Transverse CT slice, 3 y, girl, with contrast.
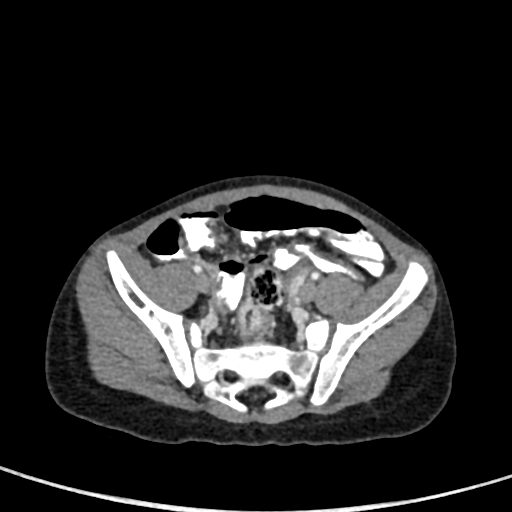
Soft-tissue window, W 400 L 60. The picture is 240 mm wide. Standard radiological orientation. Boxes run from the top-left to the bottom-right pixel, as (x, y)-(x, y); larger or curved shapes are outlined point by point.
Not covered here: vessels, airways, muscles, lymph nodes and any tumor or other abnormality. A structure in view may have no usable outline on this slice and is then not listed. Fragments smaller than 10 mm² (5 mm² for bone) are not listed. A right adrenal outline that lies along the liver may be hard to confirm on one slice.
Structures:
Large bowel: outline (255, 194) (278, 195) (350, 214) (381, 244) (384, 252) (382, 277) (373, 276) (323, 241) (299, 233) (297, 238) (304, 238) (362, 272) (365, 284) (348, 275) (325, 275) (315, 267) (303, 267) (285, 286) (285, 299) (276, 309) (247, 302) (245, 291) (243, 301) (222, 314) (216, 311) (212, 301) (210, 276) (199, 263) (159, 263) (144, 247) (146, 237) (163, 220) (183, 212) (210, 210) (219, 213) (217, 222) (226, 231) (228, 240) (215, 253) (204, 250) (201, 253) (204, 260) (215, 261) (229, 256) (250, 260) (294, 240) (291, 236) (275, 235) (259, 241) (257, 248) (240, 244) (222, 216) (231, 201)
Rectum: (236, 304)-(273, 340)
Bone: outline (109, 251) (115, 252) (134, 283) (150, 300) (182, 317) (193, 367) (197, 350) (191, 342) (190, 327) (193, 323) (200, 329) (200, 346) (207, 350) (262, 344) (303, 353) (308, 349) (305, 329) (313, 322) (326, 320) (327, 338) (323, 347) (315, 352) (317, 360) (309, 380) (298, 389) (302, 393) (296, 392) (296, 384) (285, 371) (276, 370) (269, 376) (269, 383) (292, 397) (285, 403) (267, 408) (266, 403) (276, 397) (276, 391) (250, 383) (233, 396) (246, 408) (239, 411) (206, 394) (204, 389) (208, 382) (198, 377) (195, 368) (193, 383) (189, 386) (183, 384) (157, 338) (117, 290) (108, 265) with a hole (224, 368) (235, 370) (244, 380) (220, 387) (213, 377); outline (411, 262) (419, 264) (427, 276) (419, 293) (405, 308) (371, 333) (358, 346) (348, 360) (333, 391) (323, 403) (314, 404) (311, 398) (320, 362) (331, 347) (337, 325) (339, 323) (356, 324) (371, 315) (394, 293)
Body surface (skin): outline (256, 174) (293, 176) (336, 188) (392, 220) (431, 255) (447, 291) (457, 346) (451, 390) (435, 419) (408, 435) (351, 445) (226, 447) (198, 442) (177, 445) (154, 443) (89, 423) (65, 411) (48, 388) (44, 352) (52, 310) (70, 271) (84, 251) (107, 230) (177, 194) (208, 182)